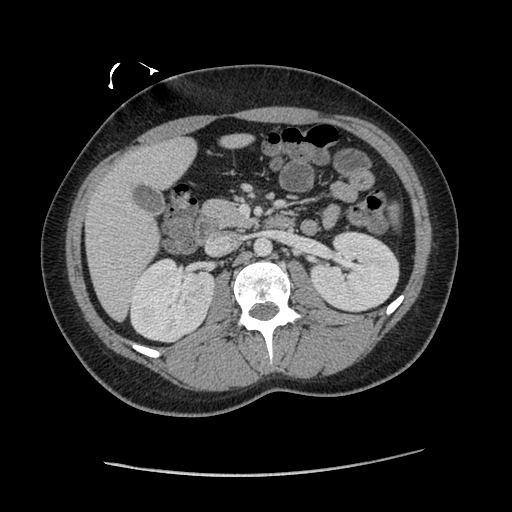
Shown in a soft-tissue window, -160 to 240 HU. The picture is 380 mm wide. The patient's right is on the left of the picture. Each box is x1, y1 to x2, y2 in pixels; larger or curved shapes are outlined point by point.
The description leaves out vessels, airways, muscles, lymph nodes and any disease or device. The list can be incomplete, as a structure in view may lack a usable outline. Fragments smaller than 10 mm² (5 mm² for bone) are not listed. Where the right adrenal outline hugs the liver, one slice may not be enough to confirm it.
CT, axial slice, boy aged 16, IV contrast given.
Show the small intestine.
Outline [322, 122, 343, 129, 345, 134, 335, 148, 360, 148, 369, 157, 373, 181, 361, 189, 352, 202, 332, 196, 330, 185, 346, 181, 333, 166, 314, 163, 313, 187, 303, 192, 290, 191, 280, 183, 277, 160, 262, 151, 261, 140, 271, 128, 285, 125, 303, 127]; outline [330, 205, 337, 205, 339, 207, 337, 218, 331, 225, 313, 234, 306, 233, 302, 230, 301, 225, 305, 220, 317, 219, 321, 213]; 33.5 cm².
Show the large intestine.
At x1=160 y1=181 x2=199 y2=254; x1=347 y1=188 x2=388 y2=234; 18.9 cm².
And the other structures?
- Spinal canal: x1=253 y1=303 x2=276 y2=319
- Liver: outline [175, 136, 189, 137, 196, 145, 195, 154, 184, 171, 164, 189, 140, 182, 132, 191, 132, 201, 155, 222, 159, 244, 133, 285, 124, 318, 118, 321, 104, 308, 94, 286, 87, 251, 86, 210, 101, 178, 118, 158, 135, 148]; x1=220 y1=133 x2=252 y2=147; 57.6 cm²
- Gallbladder: x1=134 y1=185 x2=163 y2=213; 3.5 cm²
- Spleen: x1=388 y1=204 x2=399 y2=225; 1.1 cm²
- Pancreas: x1=202 y1=198 x2=254 y2=228; 5.6 cm²
- Duodenum: x1=194 y1=213 x2=212 y2=244; x1=265 y1=215 x2=292 y2=228; 4.1 cm²
- Right kidney: outline [165, 258, 169, 258, 180, 268, 207, 272, 213, 279, 211, 299, 204, 318, 191, 332, 171, 342, 158, 341, 141, 334, 134, 327, 130, 316, 132, 295, 139, 277, 152, 264]; 29.0 cm²
- Left kidney: outline [342, 233, 357, 233, 374, 238, 391, 251, 397, 262, 398, 275, 393, 290, 382, 302, 368, 309, 347, 311, 335, 307, 317, 292, 312, 283, 312, 268, 332, 260, 332, 238]; 27.8 cm²
- Bones: x1=133 y1=345 x2=158 y2=357; outline [259, 262, 275, 264, 286, 275, 290, 284, 287, 306, 297, 314, 292, 320, 274, 328, 271, 357, 263, 334, 259, 330, 249, 330, 241, 322, 243, 311, 234, 294, 234, 284, 238, 274, 247, 266] with a hole [266, 300, 274, 302, 279, 307, 279, 311, 271, 319, 263, 321, 248, 315, 248, 310, 255, 303]; x1=386 y1=296 x2=403 y2=313
- Skin surface: outline [240, 64, 286, 66, 337, 80, 381, 106, 425, 145, 447, 182, 457, 218, 457, 261, 449, 296, 439, 323, 420, 355, 399, 374, 368, 389, 331, 397, 274, 391, 236, 409, 201, 417, 145, 411, 124, 402, 102, 386, 84, 367, 62, 334, 48, 303, 42, 277, 40, 244, 44, 222, 52, 200, 74, 161, 120, 105, 165, 78, 193, 70]